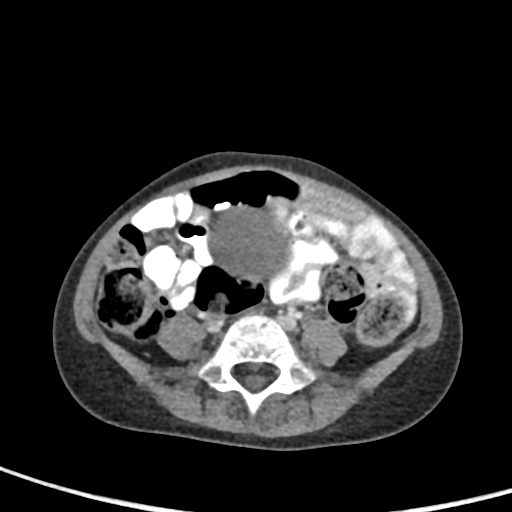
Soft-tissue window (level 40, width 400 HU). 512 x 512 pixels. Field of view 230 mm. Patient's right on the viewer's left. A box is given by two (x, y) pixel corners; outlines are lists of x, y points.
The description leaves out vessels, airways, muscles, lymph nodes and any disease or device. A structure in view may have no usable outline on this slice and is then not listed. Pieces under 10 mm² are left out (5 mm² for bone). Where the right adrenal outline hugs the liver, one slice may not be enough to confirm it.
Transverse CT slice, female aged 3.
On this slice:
| Structure | Location |
|---|---|
| Large bowel | outline (125, 222) (133, 223) (143, 233) (146, 249) (141, 270) (165, 295) (177, 313) (167, 319) (157, 334) (147, 341) (133, 341) (114, 335) (95, 316) (102, 261) (112, 237); outline (209, 264) (219, 265) (237, 274) (262, 280) (266, 286) (264, 300) (255, 307) (230, 317) (218, 317) (199, 311) (192, 304) (196, 279) (201, 268); outline (345, 261) (354, 262) (361, 268) (371, 298) (390, 293) (403, 305) (403, 327) (398, 336) (383, 347) (374, 350) (362, 349) (345, 331) (334, 325) (323, 310) (321, 275) (328, 267) |
| Small bowel | outline (258, 168) (274, 170) (320, 194) (372, 212) (387, 225) (417, 278) (417, 310) (409, 325) (406, 325) (403, 300) (391, 291) (372, 296) (363, 267) (352, 259) (330, 263) (320, 271) (320, 296) (315, 303) (289, 307) (271, 304) (269, 285) (286, 262) (288, 246) (277, 225) (266, 214) (246, 206) (230, 207) (219, 215) (208, 240) (213, 262) (198, 270) (189, 306) (182, 311) (173, 306) (144, 273) (148, 239) (143, 229) (129, 218) (153, 199) |
| Bladder | outline (233, 208) (247, 208) (263, 214) (283, 237) (286, 245) (285, 260) (271, 276) (260, 278) (235, 271) (221, 264) (213, 254) (210, 247) (212, 233) (221, 215) |
| Bone | outline (254, 316) (271, 320) (279, 326) (297, 360) (311, 374) (312, 380) (289, 393) (274, 392) (267, 395) (253, 411) (241, 392) (233, 389) (221, 391) (203, 380) (200, 374) (217, 353) (229, 330) (240, 320) with a hole (248, 360) (271, 361) (280, 369) (280, 375) (262, 392) (251, 394) (244, 390) (229, 372) (235, 363) |
| Body surface (skin) | outline (226, 151) (298, 157) (326, 166) (394, 212) (433, 253) (447, 275) (459, 305) (461, 354) (447, 391) (419, 421) (393, 435) (363, 443) (301, 450) (264, 450) (118, 427) (92, 415) (70, 393) (56, 364) (52, 332) (58, 294) (77, 253) (121, 204) (148, 183) (189, 160) |